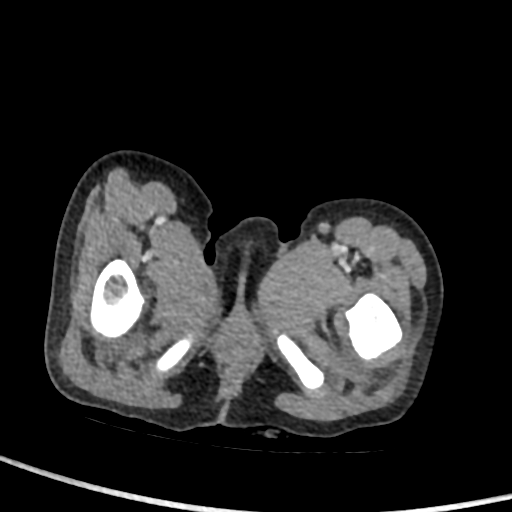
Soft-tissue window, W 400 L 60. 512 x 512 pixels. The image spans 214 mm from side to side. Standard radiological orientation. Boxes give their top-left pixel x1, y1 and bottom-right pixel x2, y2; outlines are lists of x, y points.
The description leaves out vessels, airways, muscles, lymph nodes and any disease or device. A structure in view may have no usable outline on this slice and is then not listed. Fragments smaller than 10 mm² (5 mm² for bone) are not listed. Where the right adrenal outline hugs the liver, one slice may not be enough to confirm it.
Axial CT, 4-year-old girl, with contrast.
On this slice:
Upper right femur: outline [116, 259, 121, 259, 129, 267, 143, 301, 138, 316, 125, 331, 117, 335, 105, 335, 91, 322, 92, 297, 101, 272, 110, 262]
Upper left femur: outline [367, 293, 376, 295, 390, 308, 401, 332, 401, 336, 396, 343, 369, 359, 361, 357, 354, 348, 349, 334, 349, 321, 345, 315]
Remaining bones: x1=157 y1=339 x2=189 y2=370; outline [283, 334, 292, 341, 306, 358, 322, 373, 323, 381, 318, 387, 313, 389, 306, 387, 300, 379, 297, 372, 282, 353, 278, 346, 277, 340]
Body surface (skin): outline [119, 150, 137, 150, 163, 158, 183, 169, 199, 185, 211, 210, 206, 222, 210, 239, 202, 252, 205, 263, 209, 265, 215, 262, 215, 242, 219, 236, 246, 219, 270, 221, 278, 230, 278, 238, 286, 243, 298, 237, 301, 224, 310, 211, 339, 198, 380, 200, 411, 217, 435, 252, 443, 286, 439, 332, 414, 404, 400, 417, 384, 425, 316, 438, 269, 426, 240, 428, 219, 423, 173, 431, 89, 408, 63, 395, 48, 373, 44, 353, 58, 232, 68, 201, 82, 175, 98, 159]